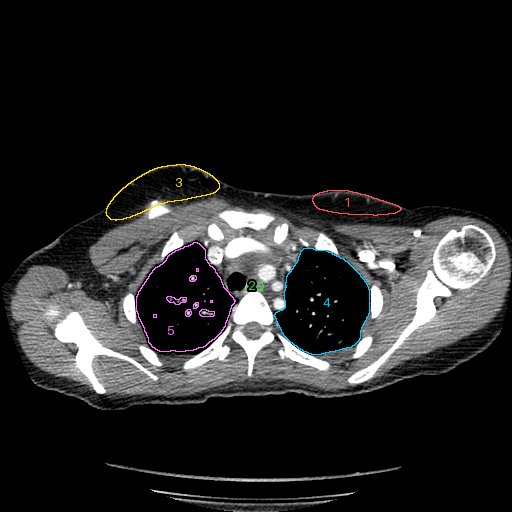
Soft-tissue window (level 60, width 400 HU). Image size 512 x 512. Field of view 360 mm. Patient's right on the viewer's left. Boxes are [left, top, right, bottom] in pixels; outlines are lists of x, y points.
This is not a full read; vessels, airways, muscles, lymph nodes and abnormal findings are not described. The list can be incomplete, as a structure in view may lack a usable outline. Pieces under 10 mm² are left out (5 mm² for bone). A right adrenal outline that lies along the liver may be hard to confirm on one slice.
Transverse CT slice, 16 y, girl, with intravenous and oral contrast.
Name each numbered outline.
1: left breast
2: esophagus
3: right breast
4: left lung
5: right lung
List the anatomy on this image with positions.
Spinal canal: outline 252,322 258,323 262,329 261,335 255,338 249,338 245,336 243,333 244,326
Right lung: outline 193,242 205,249 205,258 235,301 223,329 205,346 185,351 159,351 148,342 136,311 136,296 155,267 175,250 with a hole 168,296 175,299 185,297 186,300 176,304 170,302 166,298 with a hole 202,309 214,314 202,316 199,313
Left lung: outline 303,248 326,250 343,258 368,286 369,313 359,340 351,347 311,354 298,348 281,332 274,314 285,306 286,276
Esophagus: [246, 281, 263, 290]
Right breast: outline 176,164 194,166 209,173 218,181 219,188 210,194 161,203 123,219 110,219 106,215 106,208 110,201 128,183 154,168
Left breast: outline 327,190 348,190 365,194 395,204 401,209 395,213 377,215 338,213 319,209 314,205 312,198 315,194
Bones: outline 74,311 80,315 91,334 104,347 133,359 153,374 156,379 151,378 125,359 98,354 92,359 92,369 94,375 105,390 102,393 97,392 86,376 75,369 75,357 78,347 73,342 60,341 55,335 56,326; outline 129,294 133,296 134,300 134,322 131,322 126,317 123,308 123,301; outline 141,346 145,346 150,349 155,354 160,365 154,365 147,360 140,350; outline 174,233 177,233 177,235 183,241 183,243 180,246 169,251 165,255 162,255 162,251 166,243; outline 228,327 229,331 222,344 229,349 229,352 222,360 216,357 190,369 185,367 187,361 208,348; [208, 224, 223, 239]; outline 225,211 238,211 248,214 265,214 271,216 273,219 265,227 259,229 255,229 249,226 233,228 220,216; outline 240,326 240,331 248,340 258,340 261,335 267,331 273,335 273,339 269,343 264,345 256,354 250,374 248,374 248,357 245,350 232,337 232,334; outline 251,291 259,292 264,297 272,315 271,323 268,325 264,325 257,321 248,321 243,324 238,324 234,320 233,314 235,307 246,293; outline 282,224 287,225 287,234 280,243 277,243 273,239 274,232 275,229; outline 280,337 287,340 302,352 326,362 326,369 321,370 313,366 292,360 285,356 282,357 280,355 280,350 284,346; outline 320,234 324,235 333,243 336,248 335,252 328,249 318,249 316,247 317,239; outline 468,225 480,228 489,236 497,259 470,287 461,289 447,286 450,291 448,296 435,296 432,300 436,310 435,318 415,329 371,377 351,383 348,379 382,356 412,321 416,311 417,289 428,271 434,270 432,258 440,240 450,230 459,232; outline 367,336 371,338 371,343 369,347 361,356 355,357 354,354 356,352 358,344 363,338; outline 373,286 375,286 380,291 383,301 381,311 379,315 376,317 373,317 371,312 371,289
Skin surface: outline 171,164 199,168 232,186 252,191 294,195 350,191 406,208 445,206 486,216 509,233 511,239 510,295 496,337 483,351 443,373 411,377 372,391 338,397 301,393 239,395 215,397 198,403 146,404 109,410 40,386 30,375 16,344 2,298 2,286 29,255 98,212 126,183 148,170